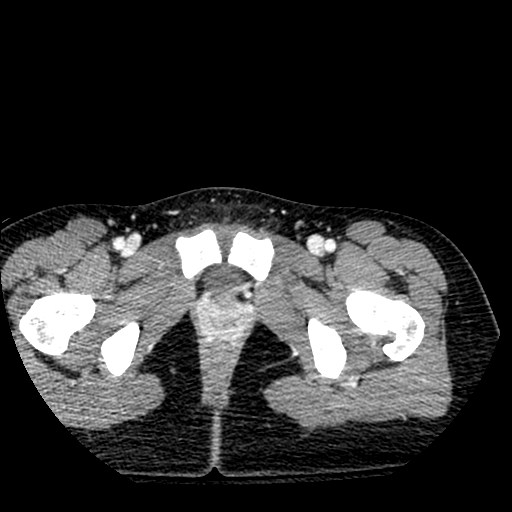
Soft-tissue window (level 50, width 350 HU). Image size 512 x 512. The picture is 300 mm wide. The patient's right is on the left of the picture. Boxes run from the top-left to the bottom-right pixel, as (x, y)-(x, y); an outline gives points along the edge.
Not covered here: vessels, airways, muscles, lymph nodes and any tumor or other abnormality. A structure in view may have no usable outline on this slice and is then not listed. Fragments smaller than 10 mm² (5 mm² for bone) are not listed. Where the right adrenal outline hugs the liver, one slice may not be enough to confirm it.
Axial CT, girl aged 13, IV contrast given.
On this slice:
Urinary bladder: outline (218, 264) (226, 264) (239, 268) (245, 275) (246, 280) (234, 286) (226, 288) (207, 287) (204, 284) (203, 275) (208, 269). Rectum at outline (215, 340) (221, 340) (233, 346) (235, 352) (233, 357) (229, 361) (214, 362) (210, 359) (210, 351) (208, 344). The right proximal femur is at outline (63, 294) (90, 296) (95, 304) (95, 312) (87, 324) (69, 336) (68, 346) (63, 353) (51, 355) (38, 350) (27, 340) (20, 330) (19, 322) (37, 299). Left proximal femur at outline (359, 290) (373, 292) (390, 300) (400, 300) (411, 306) (420, 315) (424, 322) (423, 336) (416, 348) (405, 359) (400, 361) (392, 359) (382, 349) (382, 346) (392, 343) (396, 339) (397, 333) (394, 330) (389, 329) (385, 334) (377, 334) (362, 329) (351, 320) (346, 307) (346, 299) (350, 293). The other bones are at outline (130, 322) (137, 324) (139, 330) (134, 354) (130, 364) (126, 369) (120, 375) (115, 376) (106, 367) (105, 362) (103, 361) (101, 346) (106, 339); outline (207, 229) (210, 229) (215, 235) (221, 260) (219, 262) (214, 262) (205, 266) (192, 277) (187, 278) (183, 274) (181, 256) (176, 247) (176, 241) (180, 237) (191, 237); outline (238, 232) (246, 233) (258, 240) (268, 238) (271, 242) (273, 254) (270, 262) (270, 268) (263, 280) (256, 279) (245, 269) (228, 261) (233, 239); outline (312, 318) (315, 318) (324, 326) (333, 328) (339, 336) (346, 352) (344, 366) (336, 378) (323, 376) (315, 366) (307, 329) (308, 323). Outer skin contour: outline (210, 186) (250, 188) (325, 207) (363, 207) (398, 212) (442, 232) (469, 261) (487, 295) (499, 334) (485, 369) (467, 400) (445, 428) (406, 463) (386, 475) (339, 480) (265, 484) (141, 483) (97, 457) (48, 406) (20, 356) (6, 314) (0, 280) (3, 228) (33, 212) (62, 204) (137, 205).